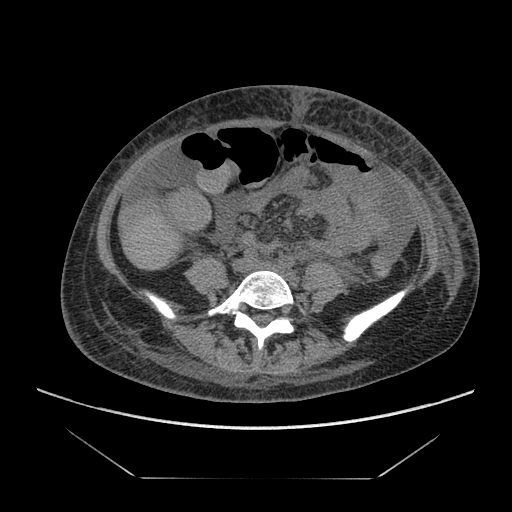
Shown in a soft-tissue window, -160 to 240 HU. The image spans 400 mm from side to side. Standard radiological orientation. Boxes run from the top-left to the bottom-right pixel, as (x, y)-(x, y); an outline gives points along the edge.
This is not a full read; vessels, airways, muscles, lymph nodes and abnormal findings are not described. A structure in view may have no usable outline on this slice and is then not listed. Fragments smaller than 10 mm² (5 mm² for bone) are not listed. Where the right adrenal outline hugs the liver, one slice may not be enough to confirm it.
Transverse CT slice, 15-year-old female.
Outlined structures:
The large intestine is at outline (237, 125) (301, 128) (308, 132) (307, 156) (295, 163) (281, 164) (259, 187) (234, 181) (225, 190) (210, 193) (207, 199) (212, 218) (203, 230) (187, 236) (181, 254) (155, 270) (134, 265) (120, 244) (119, 210) (144, 196) (183, 185) (195, 186) (196, 167) (178, 149) (180, 140) (193, 132); outline (375, 253) (384, 255) (388, 258) (390, 262) (389, 271) (383, 279) (375, 277) (370, 265) (369, 259). Small intestine at outline (247, 231) (253, 232) (261, 241) (268, 244) (276, 236) (281, 240) (282, 244) (268, 253) (262, 254) (242, 241) (242, 234); outline (311, 133) (333, 139) (375, 165) (383, 185) (381, 211) (389, 222) (389, 229) (379, 240) (349, 255) (316, 257) (301, 263) (294, 257) (293, 244) (319, 239) (326, 229) (325, 218) (320, 213) (309, 217) (296, 214) (300, 198) (285, 193) (272, 198) (263, 213) (256, 215) (248, 209) (247, 197) (281, 173) (305, 162) (310, 154) (308, 136). Skeleton: outline (152, 296) (165, 303) (173, 315) (171, 317) (168, 317) (162, 313) (151, 299); outline (264, 271) (275, 273) (285, 282) (292, 301) (269, 308) (255, 307) (242, 301) (236, 309) (250, 318) (260, 328) (265, 327) (274, 320) (283, 319) (289, 322) (292, 330) (287, 333) (277, 331) (271, 333) (259, 346) (257, 338) (247, 328) (238, 327) (234, 323) (236, 315) (231, 310) (212, 313) (210, 311) (221, 305) (248, 276) (255, 272); outline (400, 292) (402, 293) (402, 296) (399, 301) (389, 311) (371, 322) (357, 337) (350, 341) (344, 337) (346, 328) (354, 317) (370, 310). Outer skin contour: outline (272, 84) (322, 88) (368, 104) (410, 132) (437, 161) (469, 213) (479, 252) (477, 294) (461, 334) (444, 352) (400, 375) (350, 391) (281, 403) (196, 399) (142, 385) (98, 365) (70, 337) (60, 300) (68, 245) (94, 184) (126, 144) (171, 111) (215, 92).